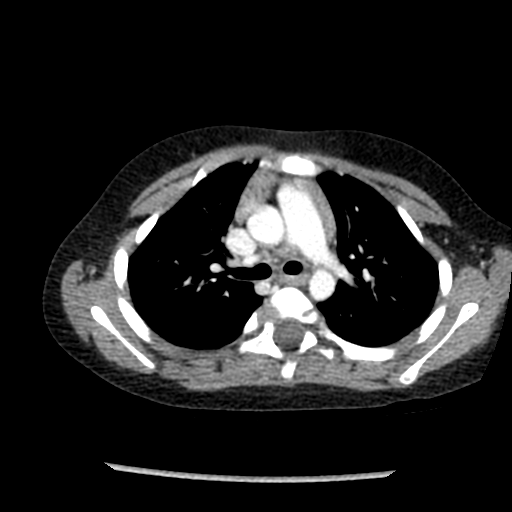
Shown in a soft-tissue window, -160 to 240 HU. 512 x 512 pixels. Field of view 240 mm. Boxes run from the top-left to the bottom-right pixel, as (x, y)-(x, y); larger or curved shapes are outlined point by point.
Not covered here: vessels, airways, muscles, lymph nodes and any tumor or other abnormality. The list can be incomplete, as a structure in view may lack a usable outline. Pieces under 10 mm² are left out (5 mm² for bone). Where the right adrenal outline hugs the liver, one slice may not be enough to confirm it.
Axial CT image, male, 4 years old, with intravenous and oral contrast.
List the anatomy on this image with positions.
Spinal canal: (275, 321)-(302, 348)
Right lung: outline (230, 164) (253, 169) (219, 238) (214, 234) (215, 215) (204, 205) (201, 207) (209, 218) (213, 245) (206, 251) (195, 253) (197, 256) (209, 256) (217, 252) (222, 259) (209, 262) (208, 277) (195, 281) (194, 270) (184, 279) (179, 279) (180, 284) (171, 289) (194, 286) (197, 294) (205, 286) (223, 278) (250, 284) (259, 303) (239, 330) (232, 334) (232, 339) (210, 347) (181, 345) (159, 333) (138, 310) (128, 278) (130, 259) (162, 217) (203, 180)
Left lung: outline (327, 172) (341, 177) (350, 176) (377, 192) (394, 209) (436, 265) (437, 291) (428, 313) (418, 325) (389, 343) (372, 346) (345, 339) (329, 326) (319, 307) (331, 297) (340, 282) (351, 288) (356, 286) (356, 277) (338, 254) (336, 219) (319, 181) (320, 176) with a hole (364, 267) (373, 276) (370, 282) (361, 276)
Thymus: outline (258, 170) (270, 170) (289, 177) (313, 180) (331, 206) (335, 223) (335, 235) (332, 242) (330, 244) (327, 242) (324, 224) (310, 192) (303, 186) (287, 180) (277, 180) (273, 184) (266, 200) (253, 207) (245, 220) (239, 223) (235, 215) (236, 208) (247, 186)
Esophagus: (278, 272)-(308, 286)
Bones: outline (93, 306) (99, 307) (104, 312) (119, 334) (149, 360) (153, 364) (153, 367) (145, 365) (120, 339) (100, 324) (93, 317) (91, 313) (91, 308); (114, 248)-(127, 287); outline (119, 298) (124, 299) (141, 319) (148, 331) (148, 341) (140, 337) (126, 321) (118, 305); (135, 214)-(157, 242); (192, 169)-(205, 184); outline (267, 322) (270, 322) (273, 326) (272, 340) (281, 353) (281, 356) (275, 357) (266, 353) (256, 353) (247, 350) (242, 351) (240, 349) (242, 344) (257, 337) (263, 331) (264, 325); (244, 313)-(257, 332); (271, 287)-(316, 322); (282, 362)-(295, 377); (284, 156)-(315, 173); (300, 332)-(316, 351); (321, 350)-(333, 358); outline (327, 330) (330, 333) (351, 344) (364, 348) (388, 349) (392, 350) (393, 353) (391, 357) (379, 361) (352, 359) (345, 355) (344, 350) (340, 345) (326, 336) (325, 333); outline (399, 206) (406, 211) (416, 225) (421, 234) (422, 241) (420, 241) (414, 235) (400, 215) (398, 210); outline (467, 303) (477, 304) (477, 311) (464, 322) (461, 323) (447, 339) (422, 363) (412, 382) (406, 384) (403, 383) (400, 380) (401, 375) (442, 340) (455, 323) (461, 308); (418, 306)-(445, 342); (439, 260)-(451, 295)
Skin surface: outline (214, 125) (285, 130) (351, 129) (399, 140) (434, 160) (483, 209) (510, 226) (510, 302) (493, 349) (477, 378) (438, 397) (371, 409) (277, 413) (206, 411) (169, 407) (130, 394) (105, 381) (67, 353) (52, 335) (43, 311) (46, 275) (60, 244) (115, 175) (135, 156) (175, 134)